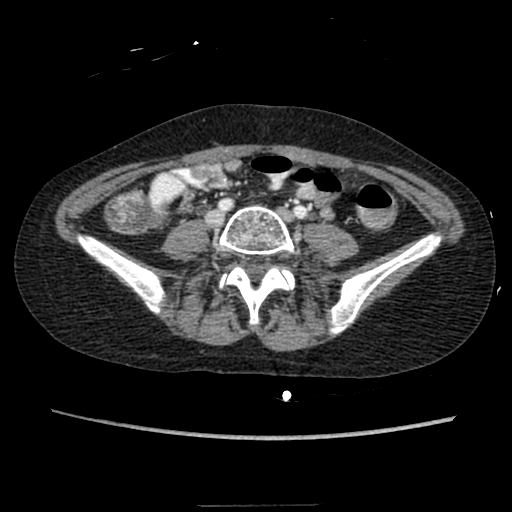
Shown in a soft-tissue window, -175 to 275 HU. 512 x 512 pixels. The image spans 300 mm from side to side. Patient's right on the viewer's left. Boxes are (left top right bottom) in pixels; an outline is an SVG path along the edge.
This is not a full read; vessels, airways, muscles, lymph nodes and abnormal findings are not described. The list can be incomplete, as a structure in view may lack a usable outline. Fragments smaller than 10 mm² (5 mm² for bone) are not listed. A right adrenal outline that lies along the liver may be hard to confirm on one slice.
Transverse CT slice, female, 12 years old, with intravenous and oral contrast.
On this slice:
Large intestine: outline M131 190H141L153 208L167 212V220L162 227L149 228L137 234H126L116 232L108 226L103 214L104 206L114 196Z; (175 189 195 213); outline M367 183H375L385 188L392 195L397 204V213L394 221L385 229L374 230L367 228L364 226L358 216L356 210V196L359 189Z; about 13.4 cm² on this slice. The small intestine is at outline M237 159L242 162L241 166L239 169L227 173L230 180V185L227 187L206 190L188 187L170 203L167 209L156 207L148 197L150 183L159 172L197 164L226 162Z; outline M257 154H274L298 164L326 166L339 172L344 181V190L333 202L330 214L323 215L311 200L297 198L295 195L297 187L292 179H286L277 188L270 185L264 174L252 170L249 165L250 159Z; about 18.3 cm² on this slice. Skeleton at outline M80 238H92L122 257L150 271L157 278L162 290L161 297L156 304L158 310L153 311L148 306L146 299L116 271L89 253L79 241Z; outline M256 206L273 212L281 219L293 245L290 250L281 249L272 253H245L220 243V237L230 219L238 211Z; outline M235 268H240L243 270L247 276L249 285L254 290H256L261 285L265 275L273 268L281 272L284 270L288 271L293 276V287L290 289L276 287L271 290L258 308L257 321L252 323L250 321V310L239 288L232 283L225 282L222 284L220 282L224 276H226Z; outline M431 235L436 236L439 241L429 253L405 263L389 273L366 296L355 316L340 331H333L332 309L340 300L342 286L347 280L393 259Z. The outer skin contour is at outline M220 104L303 106L340 114L380 130L464 184L485 211L495 247L493 292L475 330L454 351L430 365L370 379L283 377L204 370L164 373L89 357L57 341L24 304L14 274L16 240L34 197L63 170L171 118Z.